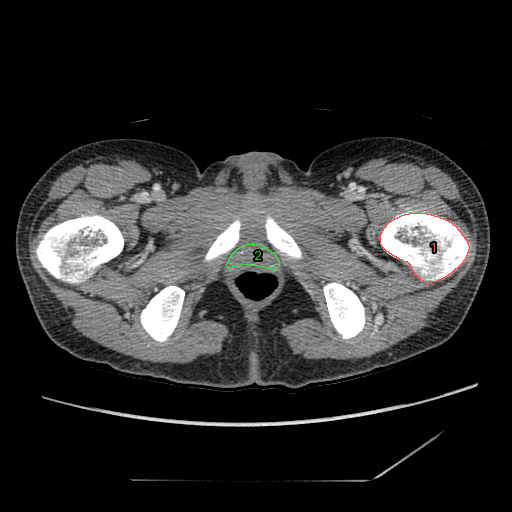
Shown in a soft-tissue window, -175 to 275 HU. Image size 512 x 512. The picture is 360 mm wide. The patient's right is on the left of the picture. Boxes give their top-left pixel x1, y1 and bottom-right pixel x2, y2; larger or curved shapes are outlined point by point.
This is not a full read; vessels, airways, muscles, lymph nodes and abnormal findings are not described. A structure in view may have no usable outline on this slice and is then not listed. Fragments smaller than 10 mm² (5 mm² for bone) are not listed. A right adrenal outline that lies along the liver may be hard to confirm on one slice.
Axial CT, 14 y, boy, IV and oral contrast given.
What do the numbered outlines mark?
1: left proximal femur
2: prostate
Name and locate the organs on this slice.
Right proximal femur: outline [87, 216, 101, 216, 110, 221, 122, 236, 123, 248, 116, 256, 97, 267, 84, 281, 71, 283, 60, 280, 45, 268, 36, 249, 46, 233, 54, 226, 67, 220]
Prostate: x1=226 y1=244 x2=279 y2=268
Rectum: x1=227 y1=267 x2=285 y2=306
Left proximal femur: outline [409, 213, 426, 213, 448, 220, 467, 240, 469, 249, 463, 262, 437, 281, 421, 280, 406, 261, 392, 255, 380, 244, 380, 234, 386, 224]
Other bones: x1=140 y1=285 x2=184 y2=341; outline [235, 221, 238, 221, 240, 224, 238, 231, 239, 235, 236, 243, 226, 252, 221, 253, 211, 259, 206, 259, 206, 255, 217, 237]; outline [268, 218, 271, 218, 293, 239, 300, 251, 299, 257, 293, 257, 281, 251, 268, 239, 265, 225]; x1=323 y1=282 x2=365 y2=338
Skin surface: outline [378, 136, 413, 140, 444, 154, 471, 179, 485, 206, 489, 224, 485, 271, 461, 324, 440, 345, 393, 365, 336, 381, 302, 387, 249, 385, 222, 389, 184, 385, 142, 374, 131, 375, 79, 359, 55, 344, 43, 329, 18, 266, 16, 228, 20, 210, 32, 187, 68, 152, 93, 142, 131, 138, 179, 150, 199, 166, 248, 152, 268, 152, 305, 166, 338, 144]